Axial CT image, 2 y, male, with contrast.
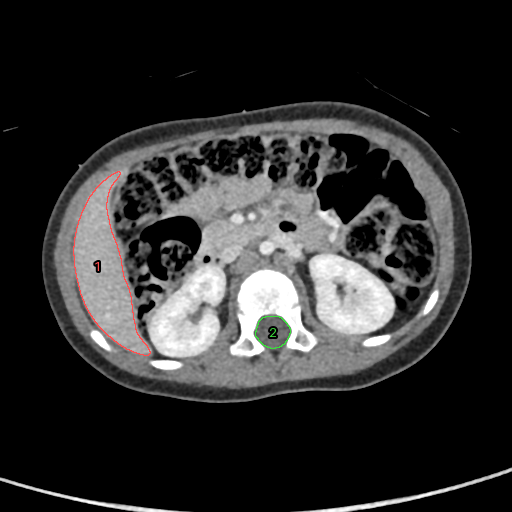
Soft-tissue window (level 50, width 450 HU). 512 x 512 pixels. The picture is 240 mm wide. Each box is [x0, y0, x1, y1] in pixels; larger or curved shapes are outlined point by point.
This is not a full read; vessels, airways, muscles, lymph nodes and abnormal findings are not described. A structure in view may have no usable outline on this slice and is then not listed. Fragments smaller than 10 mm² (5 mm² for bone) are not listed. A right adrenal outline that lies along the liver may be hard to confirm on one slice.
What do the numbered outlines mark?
1: liver
2: spinal canal
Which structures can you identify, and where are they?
- Liver: outline 117,171 120,174 107,197 107,214 131,296 135,328 150,351 148,355 126,349 97,325 84,304 75,273 73,246 81,212 95,188
- Large intestine: outline 340,131 365,135 392,152 409,169 416,187 427,201 437,250 437,270 414,309 402,319 395,316 396,301 390,289 360,261 340,250 338,220 330,212 319,209 310,192 288,185 274,189 263,174 248,179 234,174 193,190 163,215 192,215 201,228 201,242 193,272 149,318 148,343 136,326 132,293 108,210 110,192 125,169 148,154 181,146 194,147 213,136 233,133 313,133 324,136
- Right kidney: outline 207,266 217,266 224,272 226,283 223,297 217,305 202,302 188,318 195,323 207,308 213,309 219,322 217,337 207,349 194,356 173,357 159,352 148,330 153,315 195,272
- Small intestine: outline 235,175 245,180 265,176 274,191 290,187 311,194 316,207 332,215 339,224 338,253 306,253 295,239 269,233 267,226 251,208 229,211 206,223 200,223 189,211 168,213 196,190
- Duodenum: outline 204,229 206,229 207,237 214,250 217,253 222,253 223,265 221,267 215,264 205,264 200,266 197,265 197,257 202,244
- Pancreas: [208, 219, 265, 251]
- Spinal canal: [255, 316, 290, 348]
- Left kidney: outline 319,254 341,256 379,279 394,301 391,319 379,329 364,334 341,333 325,325 317,315 317,295 309,268 309,260
- Bones: [91, 330, 110, 350]; [151, 360, 181, 369]; outline 264,269 277,271 291,281 297,294 296,304 300,307 301,324 316,340 309,350 303,351 287,346 291,328 282,316 272,312 261,315 253,330 253,335 263,350 250,356 231,353 230,347 238,341 242,331 238,317 242,312 238,302 240,287 250,275; [363, 335, 389, 346]; [423, 290, 437, 313]
- Skin surface: outline 312,100 357,104 402,122 439,155 455,179 469,222 471,269 461,304 441,338 406,369 365,387 345,391 307,390 235,403 208,403 143,393 121,385 95,369 62,332 50,306 42,275 42,246 48,221 60,193 78,167 107,142 143,126